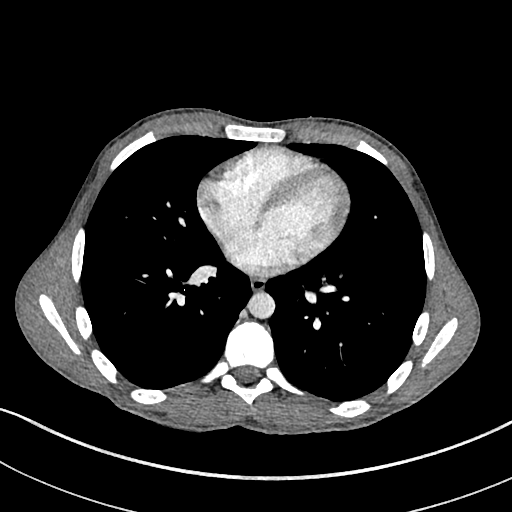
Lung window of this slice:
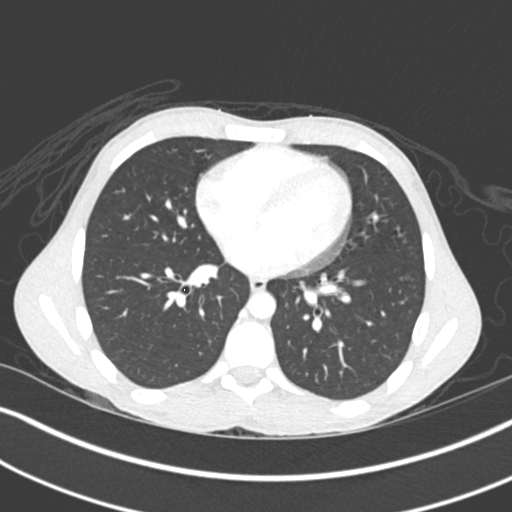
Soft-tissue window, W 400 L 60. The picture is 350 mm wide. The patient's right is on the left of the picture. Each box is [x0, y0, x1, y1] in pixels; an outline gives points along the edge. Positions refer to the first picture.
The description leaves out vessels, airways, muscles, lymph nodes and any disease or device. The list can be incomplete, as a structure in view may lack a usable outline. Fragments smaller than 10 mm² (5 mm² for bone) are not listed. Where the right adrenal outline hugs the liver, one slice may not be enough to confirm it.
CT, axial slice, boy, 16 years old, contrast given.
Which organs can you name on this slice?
Right lung, heart, spinal canal, esophagus and left lung.
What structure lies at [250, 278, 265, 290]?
Esophagus.
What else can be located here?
- Right lung: outline 173,136 224,138 253,144 216,163 201,176 195,190 195,207 205,229 225,261 247,277 250,293 225,338 221,354 209,370 190,381 152,389 137,385 126,377 100,347 84,302 82,266 88,218 112,173 141,148 with a hole 179,215 186,221 184,228 177,222 with a hole 204,263 218,267 216,277 199,288 183,286 181,283 191,272 with a hole 167,267 174,273 173,279 165,274 with a hole 169,291 184,293 186,303 179,306 174,301 164,308; 136.3 cm²
- Heart: outline 263,144 283,146 320,160 339,175 349,195 349,210 336,238 305,263 270,277 248,275 230,263 197,206 198,186 211,169; 70.0 cm²
- Spinal canal: [234, 365, 259, 384]
- Left lung: outline 295,144 335,144 380,162 403,189 421,230 425,296 407,352 382,384 353,399 329,399 295,385 282,372 274,350 270,319 276,309 276,301 266,290 266,283 302,268 325,251 342,232 352,201 342,176 322,157 298,151 292,147 with a hole 324,275 337,291 319,294 315,304 308,303 303,289 316,290 with a hole 343,294 350,297 348,302 341,300 with a hole 316,316 322,322 318,330 311,325; 117.6 cm²
- Bones: outline 42,294 49,298 52,302 65,329 77,346 79,353 75,353 72,350 62,335 44,314 39,302 39,298; [71, 230, 84, 281]; [76, 307, 91, 338]; outline 94,350 100,352 115,368 115,382 110,381 97,368 92,359 92,352; outline 149,132 153,134 155,139 153,141 146,143 136,149 114,168 111,167 112,162 116,156 124,148; [131, 389, 165, 404]; outline 222,362 225,362 227,364 228,368 225,373 214,377 209,381 204,381 204,379 212,372 216,366; outline 269,368 276,368 285,381 301,393 289,391 271,379 269,381 272,385 271,389 256,396 249,404 234,391 222,385 222,379 227,374 235,380 235,383 239,387 252,389 262,379 269,378 266,373 266,371; [225, 323, 273, 367]; [226, 125, 283, 141]; [330, 400, 369, 417]; outline 361,141 365,142 380,153 385,158 386,163 382,162 368,153 357,149; outline 407,361 411,362 410,372 401,385 389,393 388,379 403,363; [413, 312, 429, 345]; outline 453,318 457,320 457,326 453,335 449,341 423,366 423,359 436,336 442,328; [423, 233, 434, 278]
- Skin surface: outline 176,108 205,108 256,122 335,118 368,128 392,144 417,174 447,246 477,304 479,331 471,352 462,364 424,397 372,425 356,431 309,432 303,435 271,435 241,427 187,431 159,425 117,407 48,365 29,344 18,322 15,309 18,285 62,225 104,147 139,120